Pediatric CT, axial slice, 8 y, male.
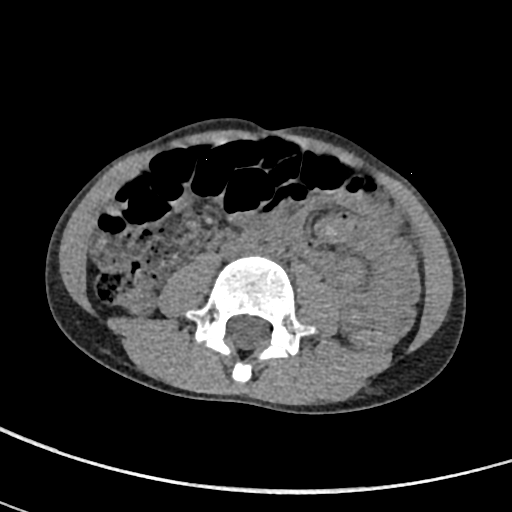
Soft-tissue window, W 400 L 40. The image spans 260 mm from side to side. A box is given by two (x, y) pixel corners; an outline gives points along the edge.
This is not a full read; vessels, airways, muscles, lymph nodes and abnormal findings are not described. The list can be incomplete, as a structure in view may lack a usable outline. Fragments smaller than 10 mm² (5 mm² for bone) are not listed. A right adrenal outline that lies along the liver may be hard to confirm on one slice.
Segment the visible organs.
Small bowel: outline (264, 134) (277, 134) (313, 150) (335, 154) (362, 168) (380, 183) (398, 206) (413, 239) (421, 284) (415, 321) (402, 338) (385, 329) (367, 326) (350, 329) (341, 337) (339, 294) (301, 259) (261, 253) (222, 258) (204, 249) (176, 269) (159, 290) (126, 271) (98, 268) (89, 259) (90, 235) (107, 199) (153, 153) (181, 144) (252, 138). Large bowel at (92, 270)-(157, 318); (346, 329)-(397, 353). The bone is at outline (250, 257) (265, 258) (284, 271) (293, 294) (296, 321) (314, 329) (308, 335) (299, 336) (294, 354) (287, 350) (285, 357) (260, 357) (271, 345) (274, 327) (257, 314) (239, 313) (227, 319) (222, 338) (229, 350) (227, 354) (209, 347) (204, 339) (196, 339) (198, 324) (187, 313) (201, 310) (208, 304) (216, 280) (229, 264); (233, 363)-(250, 381). Body surface (skin) at outline (214, 118) (241, 119) (271, 132) (301, 126) (334, 132) (390, 166) (428, 202) (453, 242) (465, 283) (465, 315) (459, 341) (447, 364) (432, 380) (399, 399) (366, 409) (326, 414) (292, 413) (244, 403) (181, 397) (153, 389) (103, 366) (65, 335) (48, 303) (46, 257) (54, 228) (66, 207) (82, 187) (112, 160) (176, 129).